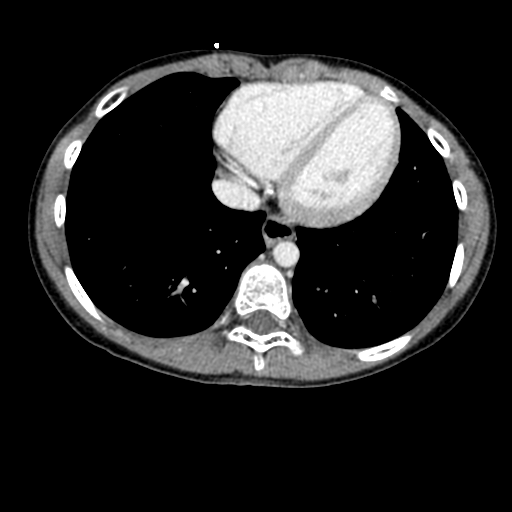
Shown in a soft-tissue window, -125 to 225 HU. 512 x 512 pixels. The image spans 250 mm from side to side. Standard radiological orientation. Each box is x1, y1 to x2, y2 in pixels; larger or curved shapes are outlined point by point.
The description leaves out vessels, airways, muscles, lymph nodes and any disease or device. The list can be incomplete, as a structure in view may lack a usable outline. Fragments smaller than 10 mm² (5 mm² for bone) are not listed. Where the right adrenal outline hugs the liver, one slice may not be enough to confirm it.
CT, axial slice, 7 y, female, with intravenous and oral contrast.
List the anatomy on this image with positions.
Vertebral canal at x1=247 y1=310 x2=274 y2=333. Right lung: outline [181, 71, 210, 77, 234, 77, 239, 82, 219, 106, 213, 119, 211, 136, 216, 167, 211, 188, 216, 198, 229, 208, 263, 211, 280, 225, 281, 234, 265, 240, 265, 249, 242, 271, 231, 299, 210, 326, 189, 335, 151, 337, 131, 331, 107, 316, 93, 303, 80, 283, 72, 268, 65, 238, 66, 195, 71, 170, 96, 123, 144, 86]. The left lung is at outline [398, 110, 404, 112, 426, 135, 443, 160, 451, 182, 457, 208, 457, 235, 449, 275, 436, 302, 407, 331, 366, 347, 330, 345, 307, 329, 294, 304, 292, 279, 300, 258, 297, 230, 341, 226, 359, 217, 377, 201, 399, 162, 402, 134]. Heart at outline [260, 80, 338, 80, 361, 88, 392, 107, 399, 130, 398, 157, 385, 184, 369, 206, 332, 227, 295, 223, 227, 159, 212, 137, 220, 108, 235, 89]. The esophagus is at x1=263 y1=215 x2=293 y2=241. The bone is at x1=54 y1=195 x2=65 y2=225; x1=64 y1=141 x2=81 y2=167; outline [67, 268, 69, 268, 72, 271, 79, 284, 89, 298, 99, 318, 92, 315, 80, 303, 73, 293, 66, 276]; outline [120, 87, 125, 89, 125, 94, 122, 99, 113, 108, 99, 116, 96, 113, 96, 109, 100, 102, 108, 94]; outline [238, 327, 249, 330, 254, 334, 258, 335, 267, 335, 273, 332, 284, 332, 293, 339, 296, 339, 302, 345, 302, 347, 300, 348, 301, 352, 294, 353, 287, 345, 274, 345, 264, 351, 258, 351, 247, 344, 236, 341, 229, 337, 229, 334, 235, 328]; x1=236 y1=264 x2=289 y2=319; outline [405, 336, 409, 338, 407, 342, 400, 349, 384, 358, 378, 360, 365, 361, 361, 359, 359, 356, 360, 353, 365, 350, 380, 346]; x1=380 y1=87 x2=395 y2=100; x1=428 y1=129 x2=449 y2=156; x1=450 y1=245 x2=463 y2=285; x1=453 y1=181 x2=467 y2=209. Body surface (skin): outline [208, 48, 266, 54, 314, 53, 368, 64, 407, 84, 444, 114, 463, 135, 478, 157, 491, 187, 496, 211, 496, 241, 489, 269, 475, 299, 455, 326, 438, 341, 383, 371, 344, 383, 309, 388, 219, 385, 173, 377, 121, 359, 84, 339, 60, 315, 38, 278, 27, 233, 32, 185, 48, 147, 70, 117, 120, 73, 159, 56].